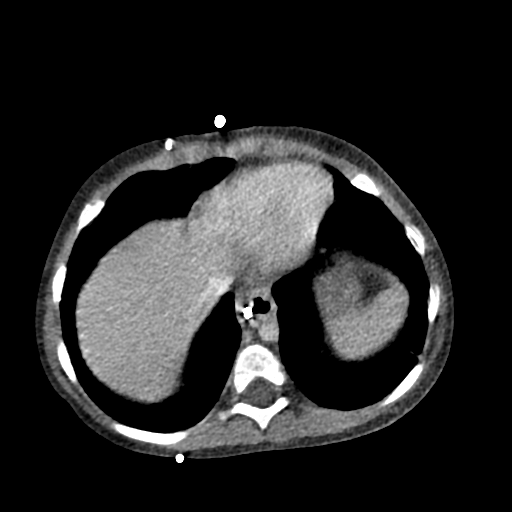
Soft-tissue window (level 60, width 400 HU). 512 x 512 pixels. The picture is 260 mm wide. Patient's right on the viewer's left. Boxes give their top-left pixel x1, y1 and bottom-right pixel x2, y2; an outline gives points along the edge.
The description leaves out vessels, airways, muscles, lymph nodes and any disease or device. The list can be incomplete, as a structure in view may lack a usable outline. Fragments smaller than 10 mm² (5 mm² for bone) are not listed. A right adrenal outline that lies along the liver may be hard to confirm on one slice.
Axial CT, male, 3 years old, with contrast.
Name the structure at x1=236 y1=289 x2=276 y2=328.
Esophagus.
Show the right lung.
Outline [212, 158, 228, 159, 231, 163, 229, 171, 203, 189, 183, 215, 151, 219, 113, 245, 97, 261, 76, 297, 74, 323, 77, 344, 86, 366, 111, 392, 142, 405, 162, 402, 183, 386, 196, 334, 225, 295, 230, 294, 233, 298, 235, 318, 241, 330, 240, 340, 216, 402, 189, 427, 167, 432, 140, 429, 108, 415, 90, 398, 78, 380, 64, 341, 60, 317, 68, 261, 80, 233, 129, 177, 140, 172, 199, 164]; 41.3 cm².
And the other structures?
- Liver: outline [162, 220, 180, 222, 193, 232, 235, 250, 249, 267, 275, 280, 270, 286, 249, 282, 230, 286, 194, 332, 173, 391, 159, 402, 145, 403, 117, 392, 90, 370, 80, 350, 75, 306, 88, 278, 108, 251, 132, 232]; 52.1 cm²
- Heart: outline [269, 161, 314, 163, 331, 175, 333, 192, 332, 203, 319, 220, 308, 258, 291, 271, 275, 277, 256, 270, 240, 251, 192, 229, 187, 222, 190, 208, 203, 191, 240, 168]; 29.8 cm²
- Spinal canal: x1=245 y1=378 x2=276 y2=406
- Left lung: outline [333, 171, 358, 190, 375, 197, 390, 212, 417, 254, 427, 284, 425, 334, 419, 352, 410, 351, 415, 358, 413, 366, 380, 399, 353, 409, 319, 404, 292, 378, 280, 352, 281, 329, 273, 293, 279, 281, 303, 272, 315, 314, 311, 352, 321, 362, 345, 365, 369, 362, 385, 354, 404, 334, 410, 314, 410, 290, 401, 277, 391, 267, 350, 245, 328, 246, 325, 243, 323, 230, 337, 198]; 36.8 cm²
- Stomach: outline [344, 256, 352, 257, 359, 264, 367, 278, 370, 297, 363, 306, 325, 321, 316, 300, 315, 282, 322, 273]; 6.6 cm²
- Spleen: outline [396, 282, 399, 282, 406, 291, 407, 308, 403, 323, 391, 340, 381, 349, 362, 359, 342, 359, 336, 356, 326, 339, 325, 324, 367, 306, 382, 290]; 9.8 cm²
- Bones: x1=52 y1=266 x2=65 y2=301; x1=58 y1=343 x2=75 y2=380; x1=78 y1=201 x2=103 y2=228; outline [117, 424, 129, 428, 134, 428, 137, 430, 158, 434, 173, 434, 177, 432, 183, 432, 185, 433, 185, 435, 180, 440, 174, 443, 153, 443, 149, 441, 136, 439, 121, 433, 115, 427]; outline [280, 398, 285, 399, 286, 404, 268, 420, 264, 427, 262, 427, 255, 419, 248, 415, 239, 412, 232, 412, 234, 406, 239, 403, 264, 409, 272, 406]; x1=234 y1=345 x2=283 y2=391; x1=352 y1=174 x2=379 y2=194; outline [418, 365, 421, 366, 421, 371, 411, 386, 394, 400, 385, 403, 386, 400, 408, 374]; x1=406 y1=227 x2=424 y2=252; x1=428 y1=289 x2=439 y2=320
- Skin surface: outline [221, 124, 302, 126, 353, 144, 392, 178, 435, 236, 453, 291, 451, 344, 443, 368, 429, 391, 413, 408, 389, 425, 359, 437, 313, 447, 219, 458, 176, 459, 133, 451, 106, 439, 77, 415, 48, 380, 36, 347, 36, 297, 50, 247, 77, 190, 99, 166, 123, 150, 150, 140, 200, 132]